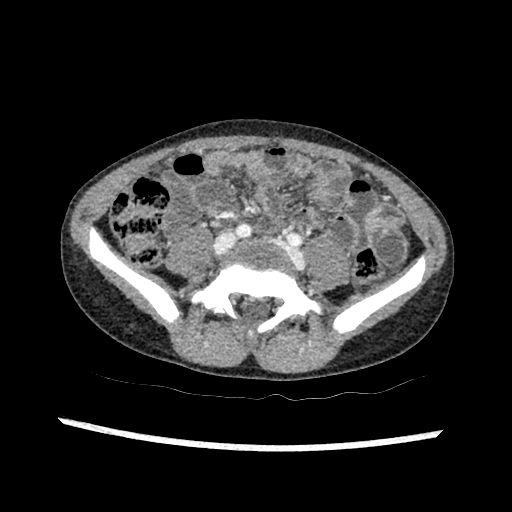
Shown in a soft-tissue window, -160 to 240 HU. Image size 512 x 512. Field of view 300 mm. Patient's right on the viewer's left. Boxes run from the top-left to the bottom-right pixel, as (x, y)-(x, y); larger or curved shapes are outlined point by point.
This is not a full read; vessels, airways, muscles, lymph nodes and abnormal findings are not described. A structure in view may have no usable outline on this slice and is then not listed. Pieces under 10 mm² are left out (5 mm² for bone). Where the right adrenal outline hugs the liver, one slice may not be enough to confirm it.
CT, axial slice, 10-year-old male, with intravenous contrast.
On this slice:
[{"structure": "small intestine", "location": ["outline (272, 146) (281, 146) (305, 156) (313, 164) (319, 159) (346, 164) (355, 176) (367, 180) (381, 202) (398, 208) (404, 214) (401, 232) (407, 245) (405, 259) (391, 267) (381, 260) (370, 244) (352, 251) (331, 237) (327, 228) (335, 215) (317, 207) (306, 193) (311, 172) (305, 177) (290, 175) (274, 187) (283, 196) (284, 209) (288, 214) (304, 206) (312, 208) (321, 224) (318, 229) (292, 223) (274, 233) (255, 231) (263, 212) (254, 196) (255, 183) (246, 175) (243, 165) (228, 165) (221, 168) (218, 177) (229, 185) (240, 212) (224, 207) (214, 214) (204, 211) (196, 221) (173, 235) (167, 236) (163, 232) (166, 213) (173, 199) (164, 171) (171, 167) (175, 157) (192, 151) (205, 155) (213, 151) (246, 152)"]},
{"structure": "large intestine", "location": ["outline (151, 169) (158, 170) (163, 175) (171, 200) (165, 210) (163, 226) (156, 235) (162, 262) (155, 267) (144, 268) (133, 265) (124, 255) (110, 226) (110, 207) (113, 199) (123, 188)", "outline (367, 246) (370, 246) (373, 249) (380, 263) (385, 269) (385, 274) (381, 279) (355, 285) (350, 276) (354, 256) (357, 252)"]},
{"structure": "bones", "location": ["outline (92, 228) (107, 248) (121, 262) (136, 273) (157, 284) (167, 293) (178, 312) (177, 316) (172, 321) (170, 322) (163, 318) (149, 301) (127, 280) (92, 257) (89, 249) (89, 233)", "outline (235, 264) (251, 270) (275, 270) (287, 275) (295, 281) (310, 300) (317, 304) (319, 312) (309, 309) (303, 315) (292, 314) (272, 328) (259, 331) (258, 327) (272, 318) (283, 304) (281, 298) (268, 295) (256, 297) (248, 293) (232, 292) (228, 295) (228, 299) (232, 305) (234, 317) (224, 310) (218, 312) (213, 308) (207, 308) (202, 301) (192, 301) (195, 293) (206, 288) (222, 270)", "outline (422, 257) (425, 261) (424, 271) (420, 282) (415, 287) (395, 297) (372, 312) (352, 330) (341, 333) (334, 327) (334, 320) (338, 315) (352, 305) (383, 290) (397, 281)"]},
{"structure": "skin surface", "location": ["outline (235, 118) (293, 122) (333, 132) (398, 169) (437, 207) (453, 241) (453, 276) (439, 317) (412, 347) (381, 363) (324, 377) (296, 381) (221, 377) (135, 351) (105, 333) (80, 308) (66, 283) (60, 256) (64, 216) (78, 190) (109, 165) (153, 142) (201, 124)"]}]